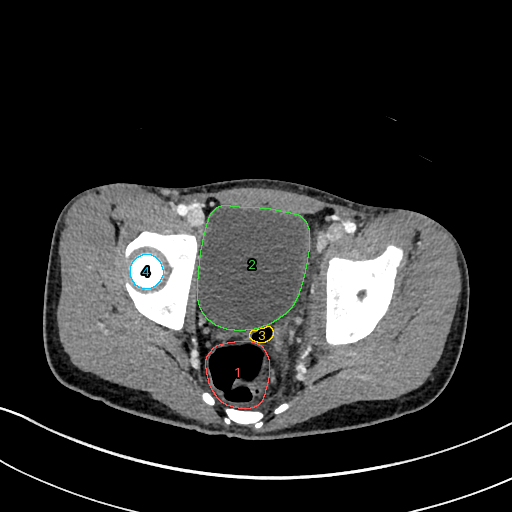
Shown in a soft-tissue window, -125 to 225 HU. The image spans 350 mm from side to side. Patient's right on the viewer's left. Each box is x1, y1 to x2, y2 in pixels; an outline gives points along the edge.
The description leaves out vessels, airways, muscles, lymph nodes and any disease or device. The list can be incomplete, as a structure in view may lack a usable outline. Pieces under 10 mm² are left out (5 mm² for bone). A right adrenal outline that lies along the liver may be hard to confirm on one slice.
Axial CT image, male, 16 years old, contrast given.
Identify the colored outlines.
1: rectum
2: bladder
3: large bowel
4: head of the right femur
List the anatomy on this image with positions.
The large bowel is at x1=249 y1=326 x2=273 y2=342. The bladder is at outline [221, 205, 270, 208, 298, 214, 309, 228, 309, 251, 299, 294, 285, 314, 267, 325, 245, 330, 226, 329, 208, 320, 199, 307, 197, 278, 202, 239, 210, 213]. Rectum at outline [234, 341, 251, 341, 261, 345, 269, 359, 269, 377, 265, 394, 262, 401, 254, 407, 238, 408, 226, 405, 216, 397, 208, 383, 205, 368, 206, 356, 216, 345]. Head of the right femur: x1=130 y1=254 x2=163 y2=288. Remaining bones at outline [144, 231, 161, 235, 191, 235, 196, 240, 197, 248, 184, 320, 179, 329, 155, 322, 141, 313, 126, 288, 127, 283, 142, 294, 157, 292, 166, 285, 173, 270, 165, 255, 151, 246, 138, 247, 126, 255, 127, 246]; x1=203 y1=393 x2=214 y2=404; x1=225 y1=409 x2=262 y2=428; x1=275 y1=404 x2=287 y2=413; outline [389, 246, 399, 249, 402, 256, 396, 267, 394, 287, 385, 313, 364, 337, 344, 344, 329, 343, 326, 339, 326, 283, 330, 260, 339, 258, 354, 262, 375, 259] with a hole [364, 288, 368, 294, 360, 305, 355, 302, 355, 295]. Body surface (skin): outline [248, 178, 293, 182, 368, 206, 417, 212, 437, 222, 454, 238, 465, 260, 469, 279, 467, 323, 455, 369, 445, 387, 430, 403, 401, 417, 355, 431, 252, 442, 204, 435, 133, 417, 78, 393, 57, 379, 46, 358, 42, 314, 52, 236, 65, 206, 82, 192, 106, 184, 186, 189].